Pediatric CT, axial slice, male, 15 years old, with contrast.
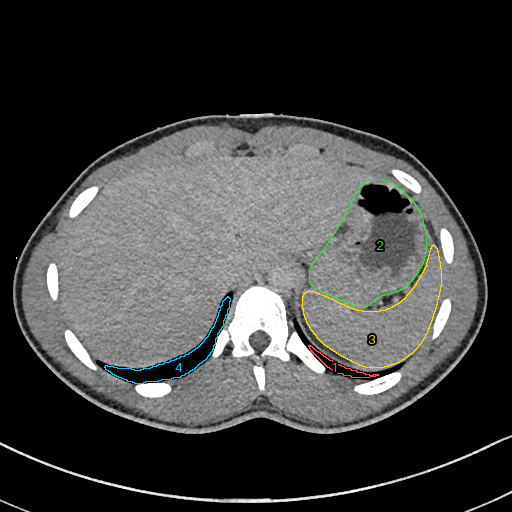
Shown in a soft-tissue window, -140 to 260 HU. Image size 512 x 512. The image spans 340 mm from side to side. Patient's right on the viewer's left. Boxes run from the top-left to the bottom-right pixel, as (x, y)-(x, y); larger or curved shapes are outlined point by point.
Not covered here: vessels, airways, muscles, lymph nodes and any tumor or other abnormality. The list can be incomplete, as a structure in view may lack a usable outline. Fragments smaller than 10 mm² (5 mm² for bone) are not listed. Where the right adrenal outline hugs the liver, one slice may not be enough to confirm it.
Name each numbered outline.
1: left lung
2: stomach
3: spleen
4: right lung
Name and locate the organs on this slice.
[{"structure": "liver", "location": ["outline (234, 156) (293, 158) (368, 170) (377, 175) (362, 180) (357, 186) (321, 247) (283, 255) (229, 289) (219, 300) (206, 334) (191, 349) (140, 367) (116, 365) (96, 357) (68, 321) (61, 298) (62, 259) (81, 216) (103, 188) (122, 178) (163, 166)"]},
{"structure": "right lung", "location": ["outline (227, 296) (230, 298) (229, 308) (223, 321) (223, 326) (215, 339) (212, 351) (205, 360) (188, 373) (171, 379) (134, 383) (118, 377) (105, 369) (104, 366) (107, 365) (139, 370) (162, 364) (187, 354) (196, 348) (208, 335) (214, 325) (222, 301)"]},
{"structure": "spinal canal", "location": ["(250, 332)-(268, 350)"]},
{"structure": "spleen", "location": ["outline (433, 244) (437, 248) (441, 268) (439, 296) (425, 337) (407, 357) (384, 367) (365, 367) (331, 350) (310, 329) (302, 308) (305, 292) (317, 292) (357, 310) (384, 310) (403, 299) (414, 286)"]},
{"structure": "left lung", "location": ["outline (308, 345) (312, 346) (330, 360) (346, 368) (350, 368) (352, 370) (356, 370) (358, 372) (363, 372) (370, 375) (378, 375) (370, 377) (351, 377) (349, 375) (337, 373) (327, 367) (310, 350)"]},
{"structure": "stomach", "location": ["outline (370, 179) (395, 184) (415, 203) (423, 220) (426, 251) (421, 267) (405, 287) (382, 295) (365, 307) (357, 307) (312, 286) (309, 270) (359, 187)"]},
{"structure": "bones", "location": ["(46, 263)-(58, 299)", "outline (66, 330) (69, 330) (82, 345) (92, 363) (96, 367) (95, 369) (88, 367) (71, 350) (65, 340)", "outline (91, 187) (97, 188) (96, 194) (77, 215) (71, 217) (69, 212) (74, 200) (83, 191)", "(135, 383)-(170, 397)", "outline (255, 286) (266, 287) (281, 298) (288, 330) (285, 342) (287, 343) (295, 332) (324, 367) (321, 373) (308, 367) (296, 354) (287, 349) (289, 356) (287, 360) (267, 354) (262, 355) (271, 341) (271, 337) (263, 329) (253, 331) (248, 337) (248, 342) (254, 351) (252, 354) (239, 357) (233, 355) (234, 345) (230, 338) (221, 352) (215, 357) (213, 355) (218, 336) (223, 330) (228, 329) (240, 296)", "(253, 366)-(265, 390)", "outline (395, 372) (398, 372) (400, 374) (399, 380) (391, 387) (379, 393) (361, 394) (354, 389) (357, 385) (369, 382)", "outline (393, 170) (399, 170) (411, 176) (419, 184) (419, 192) (411, 190) (399, 181) (393, 174)", "outline (445, 299) (449, 300) (451, 306) (450, 312) (441, 331) (436, 337) (433, 338) (433, 325) (440, 306)", "(440, 229)-(453, 263)"]},
{"structure": "skin surface", "location": ["outline (216, 114) (303, 116) (375, 134) (413, 155) (454, 203) (483, 262) (487, 282) (485, 312) (474, 340) (461, 359) (414, 402) (375, 423) (338, 433) (303, 431) (264, 418) (205, 433) (181, 433) (127, 419) (92, 403) (61, 380) (28, 343) (14, 309) (14, 275) (26, 243) (58, 199) (88, 166) (124, 142) (174, 122)"]}]